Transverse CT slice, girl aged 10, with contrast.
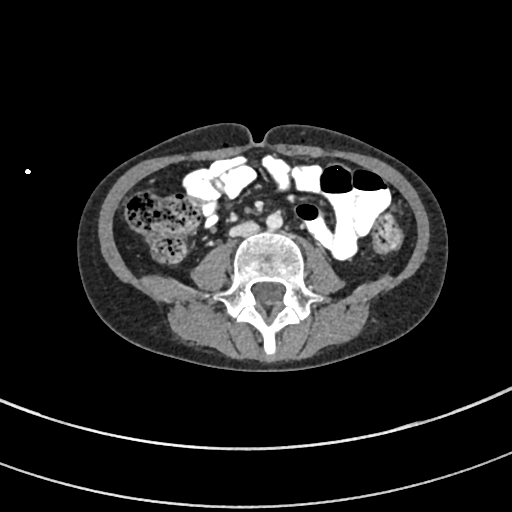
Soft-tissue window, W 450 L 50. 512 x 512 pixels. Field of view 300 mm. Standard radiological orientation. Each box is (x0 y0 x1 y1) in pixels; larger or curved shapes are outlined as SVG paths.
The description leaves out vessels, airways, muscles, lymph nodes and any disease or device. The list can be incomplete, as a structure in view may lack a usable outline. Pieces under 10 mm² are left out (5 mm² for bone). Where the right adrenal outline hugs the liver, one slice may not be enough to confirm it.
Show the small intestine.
Outline M236 155H242L249 160L246 163L256 171L257 177L235 198L228 199L223 195L218 199L220 205L217 210L219 219L212 227L205 230V217L202 208L193 197L186 193L181 180L192 170L206 168L218 159Z; outline M266 154L282 158L291 167L302 164L324 167L331 162H340L351 170L360 167L375 172L387 183L391 202L376 218L369 233L357 240V251L352 257L345 260L333 258L294 214L295 205L314 203L322 210L326 224L333 232L335 215L329 201L317 193L296 190L292 182L287 191L276 193V184L261 162Z; 33.9 cm².
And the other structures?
Large intestine: outline M143 190L161 197L181 192L192 199L201 211V223L187 236V254L179 263L164 264L154 260L150 253V246L144 237L130 228L126 221L124 209L127 200L134 193Z; (372 213 403 254); 17.1 cm²
Bones: outline M265 233L284 236L296 245L303 263V283L316 297L309 304V312L304 318L283 326L274 334L275 349L272 353L265 350L262 333L251 323L239 321L232 316L220 298L233 283L234 262L240 245L251 236Z with a hole M257 281H277L286 289L285 307L269 326L254 308L255 301L250 288Z
Skin surface: outline M225 122L243 127L257 143L272 129L286 124H305L340 132L396 158L425 183L435 197L445 222L447 266L433 306L412 329L380 347L318 367L294 371H235L149 351L131 343L104 322L84 289L76 252L80 219L88 199L115 168L133 156L189 130Z